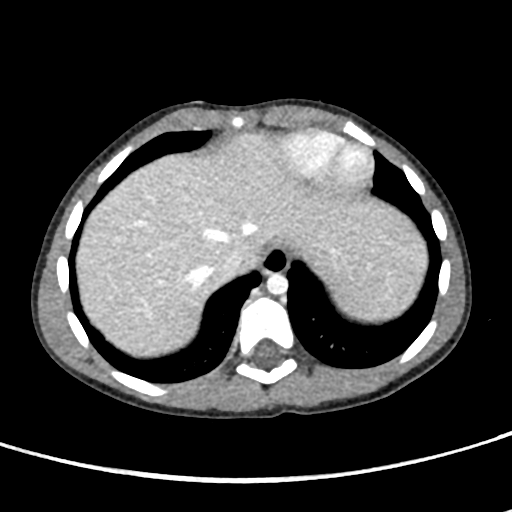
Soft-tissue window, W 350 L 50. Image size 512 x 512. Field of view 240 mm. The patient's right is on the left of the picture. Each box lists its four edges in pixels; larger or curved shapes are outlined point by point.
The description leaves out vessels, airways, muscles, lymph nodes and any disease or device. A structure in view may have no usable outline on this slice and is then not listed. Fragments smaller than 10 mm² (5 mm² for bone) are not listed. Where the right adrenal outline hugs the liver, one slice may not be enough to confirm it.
CT, axial slice, female, 3 years old, with contrast.
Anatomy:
- Right lung: outline (72, 274) (77, 302) (88, 324) (114, 349) (137, 361) (154, 361) (185, 351) (197, 340) (206, 305) (217, 291) (251, 274) (256, 275) (257, 283) (243, 301) (227, 350) (215, 366) (179, 381) (151, 381) (117, 368) (95, 347) (76, 311) (71, 286); outline (169, 132) (207, 132) (209, 135) (202, 143) (194, 148) (165, 153) (131, 170) (96, 200) (98, 192) (103, 184) (131, 154) (154, 138)
- Left lung: outline (376, 152) (402, 171) (429, 214) (441, 253) (437, 298) (429, 321) (400, 354) (373, 367) (335, 367) (310, 354) (292, 328) (287, 309) (288, 276) (294, 271) (297, 261) (302, 261) (320, 280) (343, 316) (362, 324) (380, 324) (400, 316) (416, 299) (428, 267) (426, 242) (415, 224) (395, 206) (373, 193)
- Heart: outline (297, 129) (324, 130) (364, 144) (372, 155) (371, 185) (356, 191) (333, 192) (314, 187) (300, 179) (283, 162) (277, 151) (281, 137)
- Esophagus: outline (274, 243) (279, 244) (284, 248) (288, 261) (287, 268) (285, 271) (280, 273) (264, 274) (259, 265) (260, 261) (265, 250) (271, 244)
- Liver: outline (239, 134) (276, 136) (277, 156) (300, 181) (331, 194) (360, 194) (386, 202) (410, 219) (424, 240) (408, 239) (394, 243) (342, 277) (326, 283) (291, 243) (278, 236) (269, 236) (261, 242) (258, 260) (253, 267) (223, 281) (205, 296) (195, 331) (187, 341) (152, 355) (126, 351) (94, 324) (82, 302) (77, 256) (88, 218) (130, 175) (147, 164) (171, 155) (206, 158)
- Spleen: outline (407, 241) (422, 242) (427, 251) (425, 276) (411, 305) (398, 316) (381, 323) (364, 322) (343, 314) (332, 297) (332, 284) (390, 247)
- Bones: left=57, top=257, right=68, bottom=291; left=65, top=202, right=82, bottom=238; left=67, top=312, right=87, bottom=346; outline (128, 147) (130, 147) (131, 149) (118, 166) (106, 178) (101, 181) (98, 181) (98, 177) (106, 165) (115, 156); outline (112, 372) (119, 372) (147, 382) (163, 390) (164, 393) (160, 395) (150, 395) (135, 390) (117, 380) (112, 374); outline (289, 359) (294, 361) (296, 365) (295, 368) (289, 373) (270, 383) (264, 383) (245, 376) (239, 373) (236, 369) (238, 366) (245, 364) (251, 368) (260, 369) (265, 372) (270, 372) (274, 368) (279, 367) (286, 360); outline (262, 297) (272, 300) (283, 308) (292, 335) (292, 342) (289, 347) (284, 347) (270, 337) (265, 336) (259, 339) (247, 353) (244, 353) (241, 348) (239, 337) (242, 312) (250, 304); left=343, top=122, right=374, bottom=145; outline (431, 322) (435, 322) (436, 325) (430, 338) (422, 348) (412, 357) (406, 361) (401, 361) (403, 355) (408, 348); left=403, top=165, right=424, bottom=193; left=432, top=210, right=446, bottom=239; left=439, top=260, right=450, bottom=294
- Skin surface: outline (287, 98) (325, 102) (361, 116) (414, 156) (443, 191) (463, 235) (471, 276) (469, 317) (450, 352) (406, 386) (365, 407) (321, 417) (286, 415) (251, 422) (189, 421) (153, 415) (90, 387) (60, 367) (45, 350) (34, 327) (32, 280) (50, 221) (82, 171) (132, 126) (169, 106) (192, 101) (251, 104)